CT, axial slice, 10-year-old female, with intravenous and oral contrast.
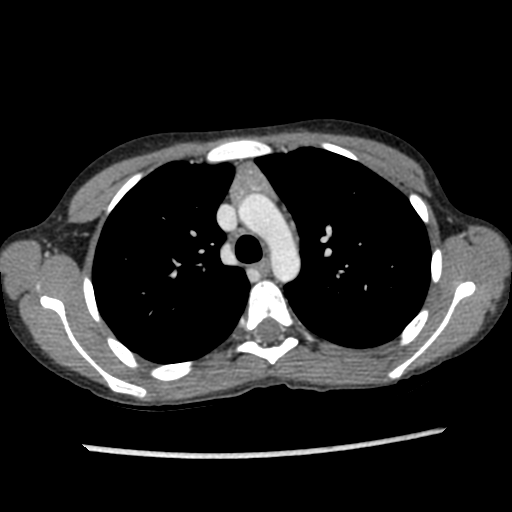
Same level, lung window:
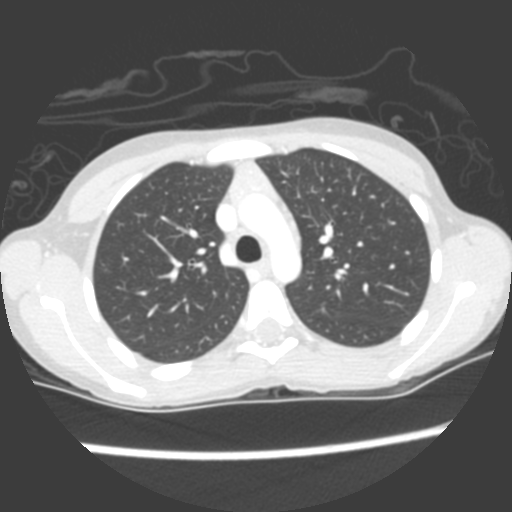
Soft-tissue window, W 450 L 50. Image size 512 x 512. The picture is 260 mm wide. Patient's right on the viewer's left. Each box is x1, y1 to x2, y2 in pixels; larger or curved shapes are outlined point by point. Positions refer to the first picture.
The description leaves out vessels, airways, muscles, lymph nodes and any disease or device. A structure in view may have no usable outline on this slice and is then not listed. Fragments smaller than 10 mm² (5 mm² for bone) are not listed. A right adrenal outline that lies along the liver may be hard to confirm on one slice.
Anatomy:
| Label | Position |
|---|---|
| Spinal canal | x1=256 y1=318 x2=281 y2=343 |
| Right lung | outline [170, 162, 207, 166, 227, 164, 233, 169, 231, 182, 215, 211, 215, 222, 225, 236, 219, 246, 219, 259, 224, 266, 234, 266, 244, 272, 249, 290, 237, 322, 220, 343, 194, 359, 160, 363, 133, 351, 114, 333, 98, 308, 92, 270, 100, 235, 117, 204, 141, 180] with a hole [172, 257, 182, 264, 174, 280, 166, 275, 173, 268] |
| Left lung | outline [308, 147, 353, 160, 382, 178, 407, 199, 425, 228, 430, 253, 429, 284, 425, 297, 419, 310, 401, 331, 383, 343, 349, 347, 322, 337, 300, 320, 284, 291, 302, 268, 300, 235, 292, 214, 256, 161, 262, 156, 287, 154] with a hole [327, 224, 332, 226, 332, 236, 322, 244, 319, 238] |
| Thymus | outline [246, 161, 252, 161, 257, 166, 271, 186, 272, 190, 269, 192, 262, 189, 253, 189, 234, 199, 231, 199, 229, 193, 235, 176, 235, 169, 240, 164] |
| Esophagus | x1=253 y1=257 x2=271 y2=275 |
| Bones | outline [43, 296, 55, 298, 63, 304, 65, 319, 72, 335, 81, 348, 101, 369, 115, 378, 142, 388, 145, 391, 145, 393, 142, 396, 139, 396, 132, 393, 115, 391, 112, 389, 105, 378, 73, 345, 66, 332, 66, 329, 60, 316, 54, 310, 46, 308, 41, 304, 40, 299]; x1=84 y1=279 x2=98 y2=319; outline [136, 175, 139, 176, 139, 179, 123, 194, 112, 208, 108, 209, 108, 206, 112, 199, 122, 186, 128, 180]; x1=108 y1=339 x2=135 y2=367; x1=153 y1=362 x2=188 y2=380; x1=208 y1=140 x2=269 y2=161; outline [287, 338, 293, 338, 297, 341, 297, 343, 281, 355, 273, 363, 271, 363, 264, 357, 247, 351, 241, 351, 238, 348, 246, 342, 254, 342, 261, 348, 278, 347]; x1=246 y1=281 x2=291 y2=329; x1=324 y1=144 x2=355 y2=158; outline [464, 282, 473, 283, 475, 286, 473, 292, 463, 297, 454, 306, 447, 323, 433, 341, 405, 367, 399, 376, 391, 377, 390, 373, 411, 358, 436, 331, 444, 320, 452, 304, 457, 287]; outline [423, 311, 427, 313, 427, 318, 422, 328, 411, 341, 408, 343, 404, 343, 404, 330]; x1=410 y1=196 x2=427 y2=220; x1=432 y1=250 x2=441 y2=280 |
| Skin surface | outline [325, 118, 370, 125, 401, 138, 424, 157, 458, 208, 510, 236, 510, 299, 493, 327, 470, 349, 425, 373, 384, 387, 333, 391, 272, 387, 189, 404, 135, 407, 108, 401, 63, 379, 36, 360, 18, 340, 1, 300, 1, 240, 43, 219, 73, 180, 98, 157, 125, 142, 156, 133, 223, 130] |